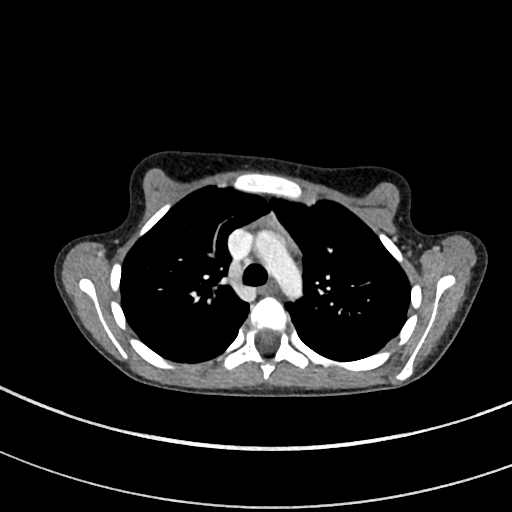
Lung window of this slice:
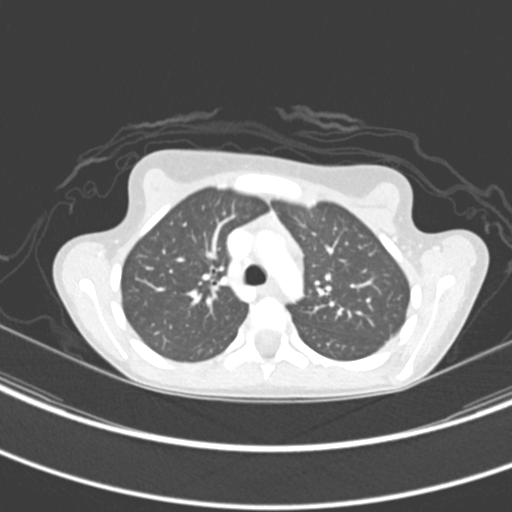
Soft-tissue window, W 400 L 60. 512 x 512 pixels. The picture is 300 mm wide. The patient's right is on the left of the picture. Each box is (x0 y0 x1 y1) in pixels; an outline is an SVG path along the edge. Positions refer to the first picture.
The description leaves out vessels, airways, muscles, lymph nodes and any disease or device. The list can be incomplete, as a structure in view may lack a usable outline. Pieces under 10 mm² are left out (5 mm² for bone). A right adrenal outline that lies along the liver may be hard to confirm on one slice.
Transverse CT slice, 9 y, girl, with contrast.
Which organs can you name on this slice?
Spinal canal, right lung, left lung, thymus and esophagus.
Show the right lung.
Outline M207 186L231 188L258 196L270 207L266 213L236 227L227 236L230 260L227 272L217 284L229 286L249 307L234 339L222 352L209 359L174 361L150 348L126 319L120 290L122 266L135 243L171 208L189 194Z with a hole M192 290L200 296L196 303L189 294Z.
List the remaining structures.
- Spinal canal: (254 330 279 353)
- Left lung: outline M275 199L308 207L320 200L343 206L376 235L404 272L410 288L405 321L399 331L374 353L340 361L321 355L300 338L286 305L303 295V254L271 208Z
- Thymus: outline M272 210L279 223L297 246L300 255H297L293 251L285 237L280 232L266 226L244 227L249 223L270 213Z
- Esophagus: (258 281 281 295)
- Skeleton: outline M83 278L88 279L93 284L96 293L97 303L103 320L115 340L124 351L126 357H124L120 353L105 330L92 298L79 287V282Z; (110 264 120 290); (111 302 124 328); outline M133 339L141 342L157 354L171 367H158L145 360L133 348L131 344V340Z; outline M166 205H168L169 207L165 213L153 225L141 234L140 232L148 220L156 212Z; outline M253 330H255L253 335L254 346L262 360L244 361L235 367L228 369L224 364L225 359L230 354L237 351L246 344V336L249 332Z; (227 330 243 351); (235 174 300 197); (250 297 286 330); (261 364 274 378); outline M294 331L298 338L307 347L320 356L333 362H352L385 352L388 354V356L377 367L357 371L350 370L336 363H331L328 365L315 363L309 358L307 359V364L303 368L286 359L276 360V353L280 346L283 334L287 336L288 345L293 350L305 358L308 357L292 342L291 338Z; (380 235 402 260); outline M447 275L453 276L455 280L449 287L442 292L437 301L435 316L424 340L415 354L412 362L411 373L407 377L399 379L397 376L405 367L430 322L434 310V304L436 301L437 283L442 277Z; (400 315 416 344); (411 285 421 307)
- Outer skin contour: outline M173 150L263 156L314 166H378L401 176L409 188L413 221L421 230L433 234L467 232L480 241L486 253L485 273L479 289L461 327L439 360L422 378L401 389L333 397L169 393L147 387L118 369L87 340L70 315L56 286L55 263L61 250L73 240L104 232L119 224L128 209L130 179L137 165L152 154Z